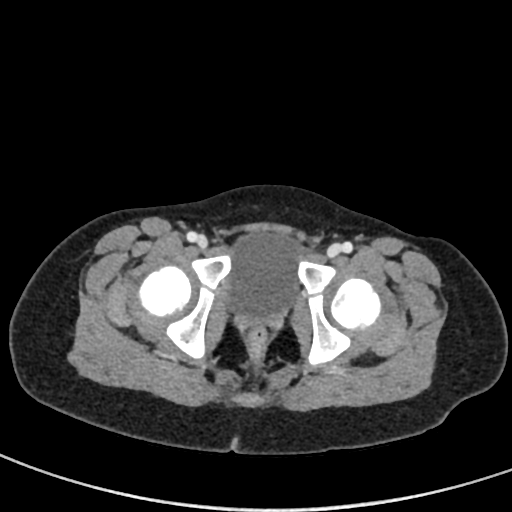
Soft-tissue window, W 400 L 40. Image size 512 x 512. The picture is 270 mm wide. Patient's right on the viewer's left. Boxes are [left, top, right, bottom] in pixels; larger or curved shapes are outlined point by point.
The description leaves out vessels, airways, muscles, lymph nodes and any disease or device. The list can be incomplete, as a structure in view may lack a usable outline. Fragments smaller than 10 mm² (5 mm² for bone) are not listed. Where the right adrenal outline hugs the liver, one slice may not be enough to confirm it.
Axial CT image, 4 y, girl, contrast given.
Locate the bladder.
Outline 255,232 285,236 296,240 300,245 295,295 285,309 271,315 238,313 232,308 229,299 231,250 240,237.
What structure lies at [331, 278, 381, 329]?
Head of the left femur.
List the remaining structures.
- Head of the right femur: [139, 265, 191, 316]
- Rectum: [248, 326, 267, 367]
- Remaining bones: outline 203,287 213,294 213,299 207,313 204,326 204,352 200,357 196,358 182,350 167,334 167,329 170,324 181,320 192,312 197,305 200,289; [192, 256, 230, 288]; [298, 261, 335, 293]; outline 320,294 322,296 322,310 324,317 332,327 349,339 349,345 332,359 313,364 309,360 313,341 313,325 309,299
- Body surface (skin): outline 260,184 310,190 407,232 436,237 456,247 490,287 510,329 510,358 495,383 461,404 438,426 413,439 371,449 302,457 213,455 149,445 62,417 43,407 24,390 10,357 9,324 29,279 59,242 86,222 110,212 191,202 234,188